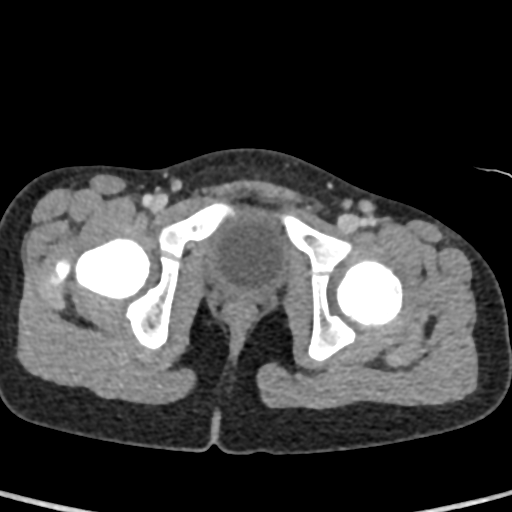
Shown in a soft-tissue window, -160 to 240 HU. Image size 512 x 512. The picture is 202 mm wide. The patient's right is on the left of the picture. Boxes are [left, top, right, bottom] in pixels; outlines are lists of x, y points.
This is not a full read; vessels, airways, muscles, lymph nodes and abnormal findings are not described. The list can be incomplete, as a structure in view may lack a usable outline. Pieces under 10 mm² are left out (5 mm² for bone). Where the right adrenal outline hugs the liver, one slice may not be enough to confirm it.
Axial CT, 7-year-old girl, with contrast.
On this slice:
Right proximal femur: [52, 259, 69, 283]; outline 117,239 127,239 136,243 148,261 147,274 141,286 133,294 122,298 91,289 84,285 76,275 76,264 83,254
Urinary bladder: outline 246,209 269,213 277,223 285,244 285,276 280,284 270,289 230,288 214,280 209,272 208,256 218,233 233,214
Rectum: [222, 300, 256, 335]
Left femoral head: outline 368,262 387,267 397,279 401,289 398,311 385,323 364,323 348,315 338,300 338,287 348,270 357,264
Other bones: outline 214,204 224,205 228,211 206,237 187,241 175,259 178,266 177,278 169,312 167,335 158,347 148,347 142,344 134,333 127,311 134,301 159,283 162,276 162,260 172,257 161,247 160,236 167,227; outline 289,216 349,246 348,252 326,274 325,297 328,312 350,328 354,337 351,342 324,359 315,359 309,353 314,327 313,269 309,256 294,244 288,234 285,219
Outer skin contour: outline 230,148 261,148 300,158 356,186 421,210 460,234 486,261 510,304 506,308 511,341 511,386 507,393 510,397 482,419 454,431 393,445 313,455 182,453 132,447 41,427 1,407 1,208 29,182 60,168 86,164 154,168